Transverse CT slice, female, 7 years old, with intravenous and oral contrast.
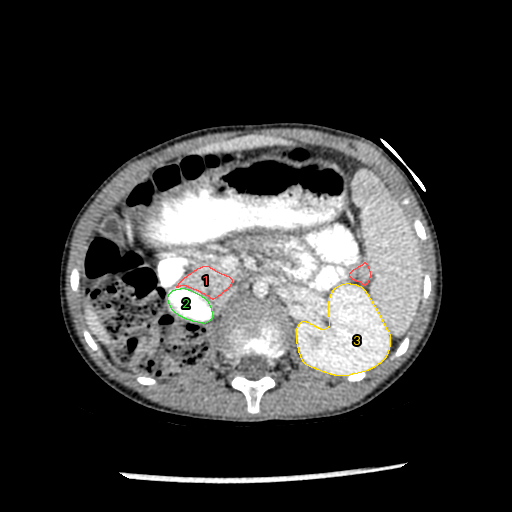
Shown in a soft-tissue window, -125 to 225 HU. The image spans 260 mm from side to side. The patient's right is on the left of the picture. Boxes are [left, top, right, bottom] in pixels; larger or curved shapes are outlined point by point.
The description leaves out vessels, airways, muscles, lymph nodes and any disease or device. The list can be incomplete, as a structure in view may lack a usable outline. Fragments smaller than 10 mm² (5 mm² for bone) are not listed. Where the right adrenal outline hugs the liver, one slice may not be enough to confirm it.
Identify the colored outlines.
1: pancreas
2: duodenum
3: left kidney
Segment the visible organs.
Spinal canal: [238, 356, 267, 377]
Liver: outline 85,302 88,302 90,304 93,311 105,329 108,337 108,342 106,344 97,338 88,325 84,316; outline 244,135 272,136 284,140 287,143 266,144 257,147 238,150 221,150 206,152 199,151 205,146 223,142
Gallbladder: [99, 216, 122, 238]
Spleen: outline 360,168 371,171 391,193 409,224 420,253 422,281 419,302 408,328 398,336 389,329 371,292 374,280 362,230 361,211 352,197 352,180
Stomach: outline 260,158 324,164 339,171 347,185 347,202 342,214 335,221 313,229 250,230 179,250 159,250 142,241 140,224 160,200 216,172
Pancreas: outline 202,266 209,266 216,271 229,276 232,279 230,286 220,295 213,299 185,285 176,287 184,277; [349, 262, 370, 285]
Duodenum: [167, 288, 213, 323]
Small intestine: [158, 258, 191, 287]; outline 336,223 352,231 361,258 347,271 345,279 325,295 309,284 297,283 282,273 267,271 255,255 232,250 224,243 226,238 243,234 314,231
Large intestine: outline 94,234 138,249 156,270 160,284 167,291 165,302 169,309 180,318 208,329 209,350 200,365 163,379 126,369 113,360 109,352 110,335 82,289 84,250; outline 218,152 231,153 235,156 236,161 170,191 140,213 131,215 121,208 130,188 159,163 189,153; [275, 145, 313, 160]
Left kidney: outline 345,283 356,284 366,291 389,331 390,346 386,357 374,367 349,375 334,375 302,361 296,343 296,328 301,321 326,328 329,325 327,308 330,294 335,287
Bones: [70, 269, 78, 290]; [84, 331, 97, 349]; [137, 377, 154, 384]; outline 266,376 270,377 274,381 274,385 263,392 259,399 258,411 252,413 248,411 248,403 243,392 235,388 231,383 236,377 243,377 250,381 257,381; outline 268,327 270,330 273,329 276,331 273,330 271,332 271,337 274,339 270,341 269,347 271,348 278,344 275,351 277,352 281,350 281,354 272,357 265,353 258,353 253,349 250,349 248,351 243,349 244,345 242,341 246,337 254,337 263,328; [348, 372, 365, 381]; [395, 338, 408, 356]; [414, 220, 426, 239]; [423, 275, 430, 297]
Skin surface: outline 272,123 314,124 356,134 385,149 407,173 427,209 439,246 441,301 433,329 418,356 394,383 368,403 341,415 305,421 239,423 182,417 140,405 113,389 90,368 66,328 60,301 60,270 70,228 100,184 134,156 195,130